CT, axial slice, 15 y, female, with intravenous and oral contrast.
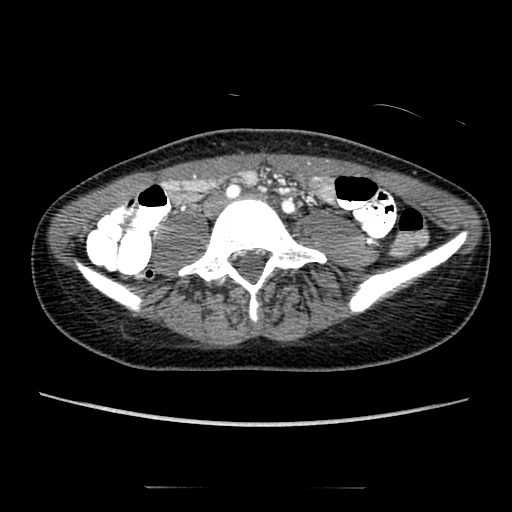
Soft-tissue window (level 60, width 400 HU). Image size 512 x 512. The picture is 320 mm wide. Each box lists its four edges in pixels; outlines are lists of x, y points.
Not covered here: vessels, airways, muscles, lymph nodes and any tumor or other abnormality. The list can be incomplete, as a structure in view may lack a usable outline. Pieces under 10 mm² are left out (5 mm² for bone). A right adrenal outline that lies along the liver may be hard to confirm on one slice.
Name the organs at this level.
Large intestine and small intestine.
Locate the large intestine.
Outline (154, 182) (162, 185) (171, 202) (169, 211) (150, 234) (149, 262) (155, 278) (150, 281) (122, 279) (104, 271) (100, 265) (95, 265) (86, 257) (85, 235) (88, 230) (95, 230) (97, 220) (110, 213) (114, 206); left=386, top=204, right=431, bottom=258.
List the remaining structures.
- Small intestine: outline (245, 170) (255, 170) (259, 174) (259, 180) (252, 187) (245, 187) (232, 179) (219, 185) (198, 201) (181, 205) (176, 205) (172, 201) (163, 181) (164, 179) (215, 179) (233, 176) (238, 172); outline (344, 175) (370, 178) (395, 198) (395, 219) (390, 231) (383, 237) (378, 238) (370, 235) (349, 211) (322, 200) (298, 179) (301, 176)
- Bones: outline (80, 265) (119, 284) (138, 297) (140, 301) (137, 308) (133, 309) (95, 287) (82, 273) (79, 268); outline (239, 200) (266, 204) (296, 243) (317, 250) (325, 257) (323, 262) (308, 261) (299, 267) (275, 267) (255, 293) (255, 319) (250, 316) (251, 294) (230, 276) (206, 280) (195, 272) (180, 274) (182, 268) (205, 253) (219, 215) (229, 204) with a hole (256, 247) (266, 249) (272, 255) (258, 281) (251, 284) (239, 275) (227, 259) (233, 252); outline (462, 233) (465, 234) (463, 242) (446, 259) (387, 291) (366, 308) (360, 311) (351, 309) (350, 301) (366, 280) (377, 274) (388, 272) (413, 262) (443, 246)
- Skin surface: outline (226, 128) (290, 128) (346, 138) (417, 164) (468, 192) (485, 212) (491, 249) (483, 293) (466, 323) (443, 343) (409, 359) (343, 372) (251, 369) (151, 371) (104, 359) (69, 339) (43, 310) (32, 280) (32, 243) (46, 210) (68, 190) (114, 164) (181, 138)